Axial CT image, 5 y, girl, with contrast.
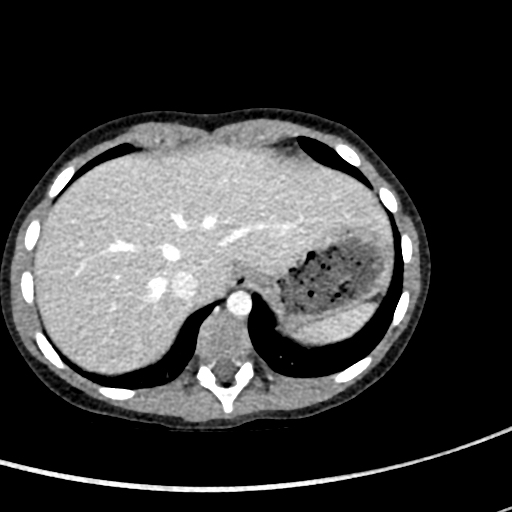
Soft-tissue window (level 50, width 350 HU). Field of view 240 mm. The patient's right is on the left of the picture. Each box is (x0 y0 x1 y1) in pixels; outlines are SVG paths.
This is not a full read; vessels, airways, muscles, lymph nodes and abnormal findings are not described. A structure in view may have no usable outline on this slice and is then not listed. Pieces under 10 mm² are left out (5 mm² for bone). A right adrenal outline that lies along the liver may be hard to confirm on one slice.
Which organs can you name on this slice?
Spinal canal, right lung, left lung, esophagus, liver, spleen and stomach.
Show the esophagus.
At (231 269 248 288).
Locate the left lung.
Outline M397 251L401 264L399 297L387 328L362 357L346 367L323 375H289L277 371L258 352L248 327L256 297L264 308L273 331L289 346L306 352L335 346L361 332L378 312L392 285Z; outline M301 138L315 140L330 148L342 160L350 166H352L360 174L361 178H358L351 173L339 169L337 167H333L331 165L322 163L314 158L300 144Z.
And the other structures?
Spinal canal: (214 360 236 381)
Right lung: outline M122 145H126L130 149L120 155L104 159L91 165L97 158L104 153Z; outline M206 307H209L210 309L197 326L193 352L178 373L171 375L170 371L167 369L162 376L156 377L152 380L145 375H140L136 382L130 378L125 377L130 374L150 369H152L157 374L160 371L158 365L172 351L188 319L193 314Z
Liver: outline M206 148L235 149L292 160L356 180L373 195L383 211L390 230L391 246H387L380 233L368 227L337 225L276 275H266L244 266L234 267L225 293L199 305L196 302L200 289L198 277L189 271H178L169 282L174 294L186 302V307L164 353L145 365L118 373H99L82 367L53 340L38 306L35 262L52 210L80 179L102 164L141 156L174 157Z
Spleen: outline M369 302L377 303L370 316L355 332L344 338L323 344H311L295 339L290 335L291 331L302 325L329 318Z
Stomach: outline M344 225L370 230L383 239L388 265L382 286L370 298L335 313L305 322L286 321L276 307L273 279L327 233Z
Bones: (21 272 33 302); (25 221 39 249); (36 333 63 367); (49 167 73 196); (100 388 133 399); outline M245 363H249L251 365L253 374L233 399L231 403V411L226 412L219 398L209 388L201 384L200 380L197 377L198 372L202 366L207 367L215 378L214 383L218 387L227 389L233 387L237 383L235 376Z; (335 358 370 382); (336 144 359 165); (380 188 397 212); (393 292 408 324); (402 235 412 262)
Skin surface: outline M259 107L298 110L345 126L377 154L414 204L429 249V284L419 319L398 358L370 386L335 407L298 419L258 421L224 431H177L107 417L81 409L60 397L33 372L1 323V245L32 189L75 140L116 118L156 110L208 113Z